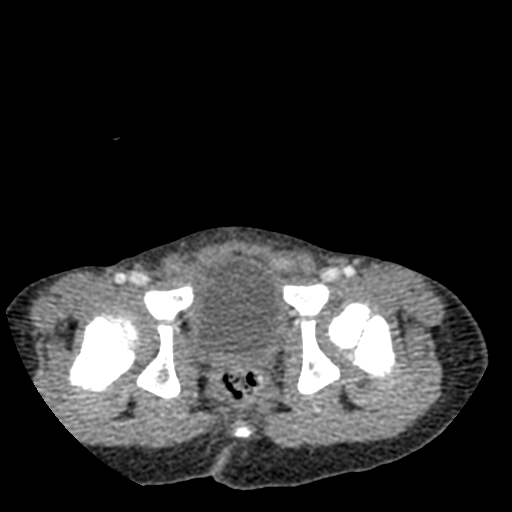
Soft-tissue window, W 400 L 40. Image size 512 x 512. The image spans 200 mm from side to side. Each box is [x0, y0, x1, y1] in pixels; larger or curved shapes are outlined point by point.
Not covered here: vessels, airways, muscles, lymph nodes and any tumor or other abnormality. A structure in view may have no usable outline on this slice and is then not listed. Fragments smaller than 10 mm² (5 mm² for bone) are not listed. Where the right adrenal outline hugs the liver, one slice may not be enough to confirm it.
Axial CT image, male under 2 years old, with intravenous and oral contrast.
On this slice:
- Small intestine: [270, 257, 297, 274]
- Urinary bladder: outline 231,255 261,266 277,284 282,302 277,334 270,344 253,350 235,353 202,351 195,346 191,331 198,281 209,263; 11.2 cm²
- Rectum: outline 230,355 254,357 264,361 271,368 275,376 276,389 266,404 256,409 243,410 226,407 210,397 207,379 213,361 217,357; 4.9 cm²
- Right femoral head: outline 96,317 107,321 130,319 135,323 139,335 138,343 127,348 135,354 128,369 116,380 97,391 91,386 86,388 79,383 74,385 70,379 70,368 80,352 86,329; 5.5 cm²
- Left femoral head: outline 353,302 369,310 365,319 366,323 380,315 387,325 390,348 394,358 390,370 383,375 376,376 354,362 356,348 366,330 365,327 361,329 357,341 351,348 337,344 330,336 330,327 334,319; 4.4 cm²
- Other bones: outline 161,324 171,326 172,328 172,360 180,389 178,394 171,398 164,398 137,384 139,375 159,353 160,335 157,327; [144, 286, 192, 320]; [283, 284, 328, 315]; outline 303,320 315,321 314,335 317,346 339,370 339,377 337,379 311,394 301,393 297,385 302,370 303,343 301,322
- Skin surface: outline 223,226 272,230 333,250 394,262 432,278 454,293 471,312 483,334 486,360 473,390 447,425 422,447 389,463 310,483 262,489 239,489 201,479 166,484 144,483 121,473 87,448 45,401 22,359 10,323 14,299 27,286 46,276 110,263 194,232